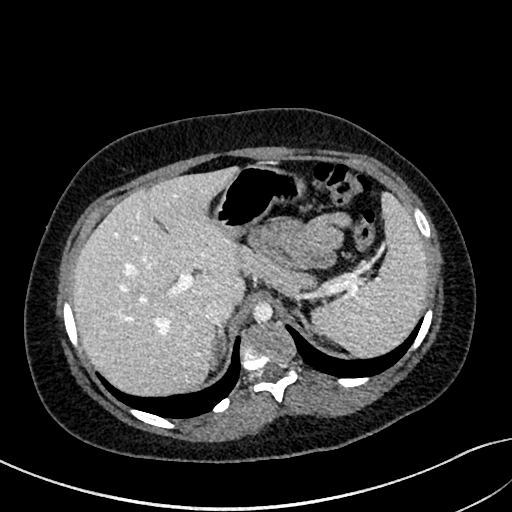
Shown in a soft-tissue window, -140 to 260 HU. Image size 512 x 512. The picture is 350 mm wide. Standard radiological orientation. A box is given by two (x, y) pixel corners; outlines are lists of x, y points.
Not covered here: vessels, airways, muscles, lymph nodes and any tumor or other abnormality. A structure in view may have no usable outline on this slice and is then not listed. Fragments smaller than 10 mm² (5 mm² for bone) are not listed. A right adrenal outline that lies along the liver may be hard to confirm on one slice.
Transverse CT slice, female, 10 years old, with contrast.
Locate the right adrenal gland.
At (212, 327)-(227, 359).
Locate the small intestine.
Outline (331, 211) (344, 212) (352, 221) (329, 268) (293, 269) (256, 251) (247, 241) (251, 232) (270, 218) (297, 216) (310, 221).
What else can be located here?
- Liver: outline (236, 166) (235, 173) (208, 201) (206, 212) (228, 237) (243, 273) (244, 286) (231, 314) (214, 328) (204, 378) (192, 389) (161, 395) (135, 395) (121, 390) (95, 367) (80, 341) (73, 307) (74, 269) (80, 252) (106, 216) (132, 194) (172, 178)
- Right lung: outline (236, 346) (237, 357) (239, 359) (239, 372) (235, 384) (210, 409) (196, 415) (189, 417) (163, 417) (156, 413) (143, 411) (121, 401) (108, 390) (106, 385) (113, 387) (122, 394) (135, 398) (171, 398) (185, 394) (196, 394) (207, 388) (211, 388) (226, 375) (232, 363) (232, 355)
- Right kidney: (210, 357)-(218, 371)
- Stomach: outline (251, 165) (272, 166) (292, 172) (301, 179) (304, 193) (293, 203) (276, 205) (245, 235) (232, 238) (214, 219) (214, 210) (237, 173)
- Pancreas: outline (240, 245) (247, 246) (258, 255) (288, 270) (310, 274) (317, 280) (317, 286) (298, 292) (291, 292) (267, 283) (255, 274) (247, 271) (242, 266) (237, 251)
- Spinal canal: (261, 364)-(282, 381)
- Left lung: outline (290, 330) (294, 330) (318, 352) (338, 360) (371, 360) (380, 358) (399, 348) (410, 337) (412, 337) (412, 340) (405, 352) (382, 371) (360, 377) (345, 377) (327, 373) (311, 365) (300, 354)
- Left adrenal gland: outline (295, 308) (298, 308) (301, 311) (303, 316) (321, 335) (320, 336) (309, 334) (300, 319) (293, 312) (293, 309)
- Spleen: outline (384, 192) (389, 192) (400, 202) (421, 234) (427, 264) (427, 291) (421, 312) (409, 334) (392, 349) (363, 358) (321, 332) (314, 324) (311, 312) (357, 292) (381, 270) (388, 251) (382, 211)
- Large intestine: (312, 162)-(372, 210); (352, 207)-(376, 253)
- Skeleton: (64, 304)-(76, 344); outline (132, 410) (137, 410) (158, 416) (166, 420) (173, 426) (160, 427) (147, 423) (136, 417) (132, 413); (214, 398)-(229, 412); outline (247, 350) (249, 350) (248, 352) (252, 356) (255, 356) (255, 359) (262, 356) (265, 356) (268, 359) (261, 367) (256, 369) (248, 369) (244, 366) (243, 363) (245, 361) (245, 353); outline (292, 370) (297, 377) (293, 382) (288, 384) (283, 389) (283, 394) (280, 401) (278, 401) (273, 394) (268, 390) (255, 391) (253, 389) (253, 387) (256, 384) (262, 382) (269, 382) (275, 384) (279, 380) (287, 376); (339, 378)-(367, 387); outline (428, 311) (431, 312) (431, 320) (429, 326) (422, 340) (416, 347) (414, 347) (413, 346) (415, 340) (424, 320) (424, 317); (415, 210)-(429, 236)
- Outer skin contour: outline (260, 108) (307, 108) (348, 120) (397, 151) (437, 190) (459, 227) (475, 282) (475, 319) (461, 369) (450, 385) (426, 406) (380, 431) (328, 451) (239, 463) (195, 463) (128, 457) (78, 439) (65, 430) (43, 405) (32, 379) (24, 342) (28, 281) (40, 241) (58, 200) (78, 170) (93, 155) (127, 134) (184, 118)